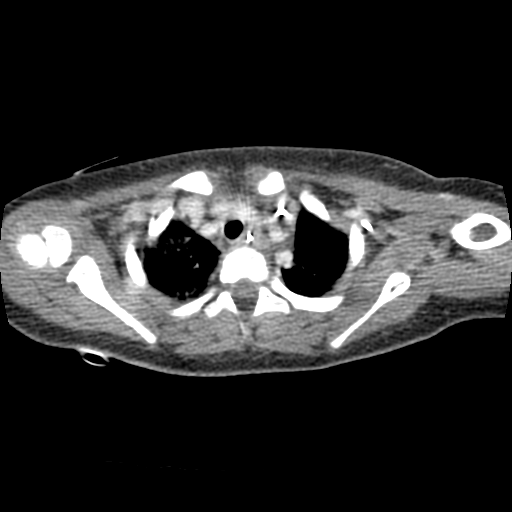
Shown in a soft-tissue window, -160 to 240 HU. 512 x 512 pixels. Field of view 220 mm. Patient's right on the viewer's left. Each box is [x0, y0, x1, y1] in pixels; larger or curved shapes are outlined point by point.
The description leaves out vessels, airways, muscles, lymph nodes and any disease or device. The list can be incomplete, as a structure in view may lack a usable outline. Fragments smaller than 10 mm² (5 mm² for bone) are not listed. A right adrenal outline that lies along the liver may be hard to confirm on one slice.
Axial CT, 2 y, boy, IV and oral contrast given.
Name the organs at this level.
Right lung, spinal canal, esophagus and left lung.
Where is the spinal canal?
Outline 241,278 247,278 252,281 257,289 257,298 255,305 253,307 243,309 237,306 232,297 232,288 234,284.
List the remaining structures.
Right lung: outline 196,238 206,240 215,249 215,261 205,279 204,286 201,289 193,287 170,293 153,285 146,270 146,262 150,256 155,252 166,254 171,251 180,252 186,250
Esophagus: [239, 225, 260, 245]
Left lung: outline 306,214 342,234 347,242 343,269 330,280 327,288 319,294 304,293 300,289 292,290 287,285 283,273 297,264 296,230 299,218
Bones: outline 46,226 63,228 67,231 71,240 71,251 67,259 56,267 50,264 45,264 41,267 29,264 22,258 16,246 19,242 19,238 23,235 36,234 39,231 42,231; outline 82,256 88,256 93,259 100,272 103,286 110,297 147,329 155,337 154,341 149,342 146,340 115,314 85,296 74,281 68,281 66,279 71,269; outline 130,240 132,240 131,244 133,246 133,250 140,262 141,269 144,274 145,282 143,286 135,287 134,283 131,284 131,277 127,269 125,259 125,253; [148, 206, 173, 236]; outline 198,171 203,172 205,174 212,186 212,190 209,194 201,194 186,190 181,187 171,186 176,180 182,176; [172, 292, 212, 316]; [205, 291, 236, 316]; outline 241,247 251,248 263,256 268,272 265,279 260,281 253,281 247,277 243,277 232,283 223,282 220,279 220,271 226,255 236,248; outline 262,286 267,288 275,296 284,300 287,303 289,309 288,312 286,313 283,311 265,311 259,315 254,315 253,314 259,295 259,289; [258, 172, 284, 194]; outline 274,277 277,277 288,290 295,294 307,298 326,298 340,296 341,300 334,308 327,311 311,311 296,308 287,298 274,290 271,286 271,282; [300, 191, 329, 219]; outline 395,272 402,272 409,277 410,284 408,287 402,293 382,304 376,309 355,328 338,346 333,346 331,343 336,338 360,318 363,317 371,309 377,301 387,279 391,274; [349, 224, 364, 265]; outline 475,213 489,214 502,221 508,227 509,238 499,245 481,250 468,248 460,244 453,237 451,230 456,224 462,222
Skin surface: outline 256,145 361,150 388,156 434,174 476,178 494,185 510,207 507,211 511,229 510,302 491,317 460,323 419,342 372,357 322,369 215,377 163,373 53,347 27,337 11,322 1,304 0,229 1,211 17,197 89,168 187,150